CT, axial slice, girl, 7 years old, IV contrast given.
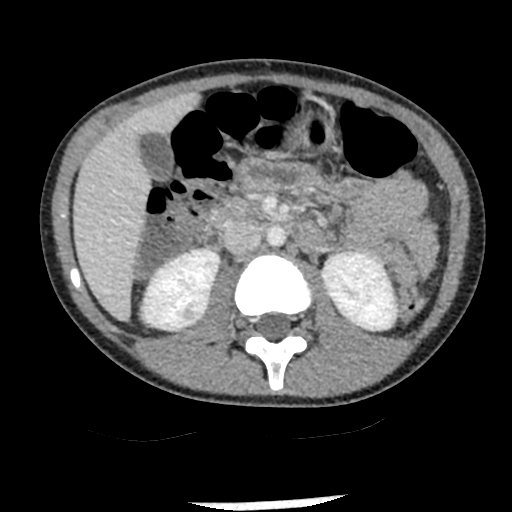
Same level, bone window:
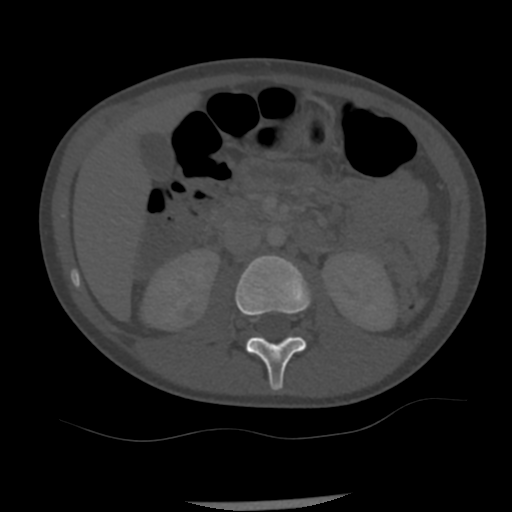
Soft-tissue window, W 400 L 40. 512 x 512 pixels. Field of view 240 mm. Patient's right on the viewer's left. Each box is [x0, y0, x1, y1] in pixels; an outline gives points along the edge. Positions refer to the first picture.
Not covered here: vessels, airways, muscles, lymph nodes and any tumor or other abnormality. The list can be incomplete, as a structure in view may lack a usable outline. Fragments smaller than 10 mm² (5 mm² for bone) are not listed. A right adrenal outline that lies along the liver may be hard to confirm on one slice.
Anatomy:
[{"structure": "spinal canal", "location": ["outline 269,311 279,311 284,313 287,317 289,328 287,333 280,338 268,338 260,332 258,326 259,318 262,314"]},
{"structure": "liver", "location": ["outline 192,92 201,94 201,98 166,131 145,129 135,139 135,154 149,184 131,263 129,318 122,322 97,299 76,255 72,220 78,173 91,148 117,124 157,102"]},
{"structure": "gallbladder", "location": ["outline 152,130 162,131 166,135 169,142 172,156 172,168 170,177 166,181 158,181 149,177 144,171 138,156 138,136 143,132"]},
{"structure": "stomach", "location": ["outline 310,109 316,109 324,112 329,118 333,131 333,141 329,149 316,155 302,153 293,144 294,126 298,118 304,112"]},
{"structure": "duodenum", "location": ["outline 250,206 258,206 279,214 312,218 325,235 326,244 324,248 313,253 306,253 297,246 287,230 277,223 272,223 260,229 250,220 236,219 231,219 224,227 222,251 215,251 204,245 204,238 216,212 220,208"]},
{"structure": "small intestine", "location": ["outline 247,155 269,161 306,162 313,164 322,174 346,174 370,181 385,180 403,168 409,169 426,186 428,210 439,231 440,252 432,272 420,283 398,284 385,263 374,254 354,246 335,249 347,209 344,203 321,203 280,190 231,193 239,174 240,160"]},
{"structure": "large intestine", "location": ["outline 272,83 288,86 304,102 291,125 288,153 269,159 229,148 236,175 214,209 200,244 167,260 144,281 135,281 134,260 148,192 152,184 168,183 174,172 169,138 171,128 189,110 198,109 211,90 255,92", "outline 342,99 355,100 405,122 420,143 415,160 382,179 367,179 351,173 344,165 340,152 338,104", "outline 404,285 416,287 427,300 422,311 412,321 405,325 403,325 399,319 399,288 400,286"]},
{"structure": "right kidney", "location": ["outline 199,248 205,248 220,256 207,304 200,318 176,330 155,329 142,324 138,318 139,309 153,274 178,256"]},
{"structure": "left kidney", "location": ["outline 344,249 355,249 369,254 385,268 397,305 397,319 390,329 363,329 347,320 335,307 322,280 321,270 324,260 330,254"]},
{"structure": "bones", "location": ["[70, 269, 80, 287]", "outline 264,255 283,258 291,262 301,273 310,298 305,309 295,313 272,310 259,315 247,315 241,312 235,301 236,287 240,277 255,258", "outline 254,336 260,336 268,342 275,344 278,344 288,336 299,336 306,342 305,348 299,352 295,352 287,362 283,373 282,386 279,389 274,390 271,388 268,370 263,360 256,354 248,352 245,348 248,339"]},
{"structure": "skin surface", "location": ["outline 242,58 283,59 329,66 393,90 427,112 452,136 477,178 483,200 485,245 479,279 469,304 448,337 419,368 395,385 365,399 324,407 257,407 201,401 165,391 131,374 96,347 65,310 48,275 40,237 41,195 52,157 70,128 103,100 140,82 195,64"]}]